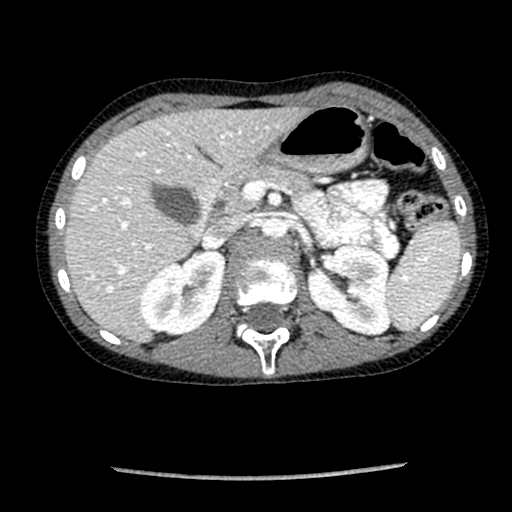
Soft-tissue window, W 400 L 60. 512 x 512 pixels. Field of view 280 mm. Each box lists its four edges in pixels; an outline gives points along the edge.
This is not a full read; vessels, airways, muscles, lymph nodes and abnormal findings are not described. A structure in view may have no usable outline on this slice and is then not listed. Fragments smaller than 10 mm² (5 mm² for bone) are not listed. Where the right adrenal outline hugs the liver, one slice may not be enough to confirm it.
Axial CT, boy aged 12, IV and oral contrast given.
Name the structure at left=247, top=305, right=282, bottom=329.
Spinal canal.
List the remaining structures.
Liver: outline (294, 106) (310, 108) (257, 153) (217, 169) (194, 186) (157, 181) (148, 187) (147, 196) (152, 206) (166, 219) (183, 226) (191, 241) (190, 251) (184, 258) (158, 268) (141, 289) (138, 309) (141, 320) (152, 334) (151, 340) (142, 342) (123, 337) (94, 320) (75, 293) (65, 242) (74, 194) (101, 150) (127, 130) (169, 114)
Gallbladder: left=150, top=184, right=201, bottom=224
Spleen: outline (441, 221) (453, 221) (457, 226) (460, 253) (455, 281) (442, 303) (422, 324) (412, 330) (399, 330) (388, 314) (388, 281) (415, 232) (423, 226)
Stomach: outline (330, 104) (348, 106) (356, 110) (365, 121) (368, 151) (360, 163) (342, 171) (311, 174) (270, 159) (270, 150) (304, 116) (316, 108)
Pancreas: outline (261, 164) (270, 164) (302, 174) (310, 179) (313, 185) (304, 196) (300, 199) (295, 199) (292, 190) (288, 186) (275, 185) (261, 178) (252, 179) (243, 186) (241, 194) (246, 200) (257, 205) (250, 210) (231, 213) (213, 223) (209, 223) (208, 219) (222, 184) (237, 172)
Duodenum: outline (245, 161) (250, 161) (251, 165) (239, 169) (228, 175) (221, 182) (211, 204) (201, 236) (198, 240) (193, 240) (190, 236) (190, 230) (200, 221) (203, 211) (198, 190) (199, 186) (205, 180) (223, 169)
Small intestine: outline (361, 179) (384, 179) (389, 186) (384, 210) (386, 223) (398, 241) (399, 248) (394, 257) (387, 258) (375, 248) (361, 242) (323, 248) (305, 219) (292, 207) (292, 202) (300, 201) (313, 189) (324, 192) (334, 184)
Large intestine: left=371, top=120, right=427, bottom=171; left=397, top=190, right=449, bottom=230
Right kidney: outline (205, 251) (221, 254) (224, 261) (219, 295) (209, 316) (194, 329) (181, 334) (168, 334) (149, 327) (141, 312) (142, 295) (149, 281) (163, 268) (173, 264) (181, 266) (192, 256)
Left kidney: outline (347, 245) (370, 248) (387, 263) (384, 302) (389, 325) (380, 334) (367, 335) (350, 329) (342, 325) (331, 312) (317, 308) (312, 301) (308, 286) (309, 273) (315, 269) (328, 273) (332, 268) (334, 252)
Skeleton: left=55, top=208, right=65, bottom=228; left=58, top=269, right=70, bottom=291; left=72, top=157, right=85, bottom=179; left=100, top=330, right=120, bottom=344; outline (242, 324) (246, 326) (246, 329) (252, 329) (264, 335) (271, 334) (280, 327) (284, 327) (288, 331) (289, 336) (287, 340) (282, 343) (275, 352) (273, 358) (272, 373) (267, 374) (263, 371) (260, 355) (257, 350) (251, 344) (245, 341) (241, 335) (238, 335) (238, 327); left=238, top=257, right=296, bottom=305; left=421, top=315, right=438, bottom=331; left=432, top=148, right=445, bottom=169; left=454, top=196, right=466, bottom=215; left=461, top=252, right=471, bottom=275
Outer skin contour: outline (332, 71) (370, 76) (402, 93) (452, 145) (479, 189) (487, 219) (487, 262) (477, 293) (454, 331) (421, 359) (390, 372) (297, 383) (220, 386) (151, 381) (110, 369) (86, 354) (63, 327) (44, 294) (35, 247) (36, 219) (46, 183) (63, 153) (84, 127) (118, 96) (155, 80) (196, 77) (263, 82)